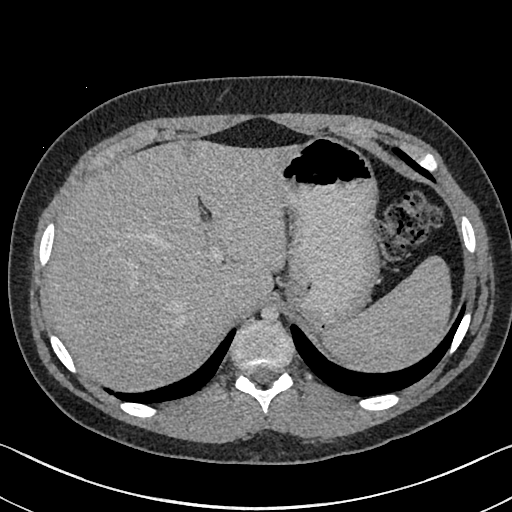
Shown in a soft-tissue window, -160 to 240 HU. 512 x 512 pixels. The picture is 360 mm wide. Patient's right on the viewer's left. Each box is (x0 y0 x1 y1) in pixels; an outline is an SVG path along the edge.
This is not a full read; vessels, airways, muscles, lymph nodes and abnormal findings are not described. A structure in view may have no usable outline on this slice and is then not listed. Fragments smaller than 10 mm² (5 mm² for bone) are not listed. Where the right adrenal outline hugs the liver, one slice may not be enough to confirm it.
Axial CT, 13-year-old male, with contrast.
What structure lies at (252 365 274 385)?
Vertebral canal.
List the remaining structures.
Liver: outline M181 140H200L245 149L302 145L276 168L285 230L283 267L273 272L271 290L231 326L207 357L188 374L148 390L117 391L86 377L76 367L69 349L53 332L46 310L44 273L52 257L58 222L72 197L87 180L124 158Z
Right lung: outline M230 333L232 334V337L229 346L219 362L215 372L208 381L192 393L182 395L174 399L147 402L127 401L117 395L118 393L142 394L151 390H157L159 388L169 386L175 382H179L187 378L207 361Z
Stomach: outline M318 136H328L348 144L362 153L371 165L378 188L372 226L379 255L377 276L363 308L320 334L296 315L286 299L287 230L277 173L283 162L308 140Z
Left lung: outline M454 325H456L449 346L441 358L422 377L400 389L373 395L345 393L319 377L296 348L291 329L292 326H296L328 362L340 368L360 374H387L409 368L429 356Z; outline M398 152L407 155L427 174H422L411 165H409L397 153Z
Spleen: outline M434 255L440 256L449 268L452 295L447 324L432 349L419 361L387 372L361 371L337 361L324 345L323 334L367 309Z
Large bowel: outline M411 188L421 190L431 203L443 209L444 225L441 229L433 230L425 243L409 246L402 259L387 262L381 254L374 219L383 218L386 206Z
Bone: (39 224 53 264); outline M53 336L61 342L69 354L73 363L74 371L70 370L54 351L51 343V338Z; (121 403 154 417); outline M285 373L290 377L292 382L291 385L286 389L278 392L269 401L267 411L265 412L262 409L261 404L255 397L236 387V381L240 376H243L247 378L256 389L265 391L270 389L273 386L274 382Z; (249 359 267 364); (360 395 397 410); (420 154 435 169); outline M466 315H469V323L467 329L456 348L453 351H450L458 327Z; (462 218 475 251)
Body surface (skin): outline M233 76H327L381 86L433 112L460 136L475 155L510 225L511 326L491 372L464 406L414 433L367 451L297 465H234L155 455L117 443L71 419L38 384L22 355L12 324L8 258L16 211L39 161L67 128L116 96L156 84Z